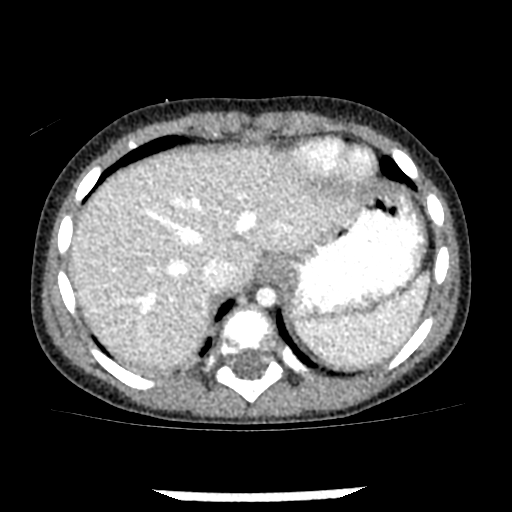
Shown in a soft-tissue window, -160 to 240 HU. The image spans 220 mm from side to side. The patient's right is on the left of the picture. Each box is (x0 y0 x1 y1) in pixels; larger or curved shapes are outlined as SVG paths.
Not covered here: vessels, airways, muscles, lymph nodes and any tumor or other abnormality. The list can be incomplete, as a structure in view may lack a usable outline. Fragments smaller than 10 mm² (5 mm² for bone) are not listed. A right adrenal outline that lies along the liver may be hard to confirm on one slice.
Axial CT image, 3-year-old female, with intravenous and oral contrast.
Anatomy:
| Structure | Location |
|---|---|
| Right lung | (121 138 174 163) |
| Left lung | (381 158 404 180) |
| Heart | outline M321 135L344 136L366 144L373 151L377 164L373 182L356 190L328 187L305 176L284 156L283 151L289 144Z |
| Esophagus | (257 253 291 284) |
| Liver | outline M226 146L270 148L313 184L356 195L338 217L306 246L290 252L262 253L247 282L215 296L201 341L186 363L164 372L130 367L115 357L95 335L74 290L70 249L82 209L110 176L132 163L177 149Z |
| Spleen | outline M426 269L430 271L429 288L412 332L390 357L375 366L352 370L331 365L315 355L294 329L291 318L325 319L379 305L404 291Z |
| Stomach | outline M381 184L409 195L421 212L427 231V248L417 274L393 295L359 309L317 318L292 315L287 308L285 286L293 272L292 257L322 237L362 193Z |
| Bones | (58 216 72 252); (58 272 75 312); (76 168 99 199); outline M93 350H97L124 369L146 380H149L152 382V385L145 389H139L127 385L110 373L95 358L92 353Z; outline M271 362H275L281 368V375L253 401L247 400L235 390L220 382L217 378L218 371L226 366L239 379L258 380L264 375Z; (224 310 268 348); (282 348 304 370); outline M427 319L431 320V326L422 342L404 360L397 365L391 367L390 363L416 330Z; (393 150 417 177); (427 194 443 225); (435 248 448 283) |
| Skin surface | outline M280 96L340 98L377 110L411 133L446 172L463 210L471 264L467 316L448 356L418 383L375 407L348 417L305 423L218 425L166 421L114 407L74 384L44 352L34 328L30 299L38 223L48 194L60 173L97 133L137 109L190 98Z |